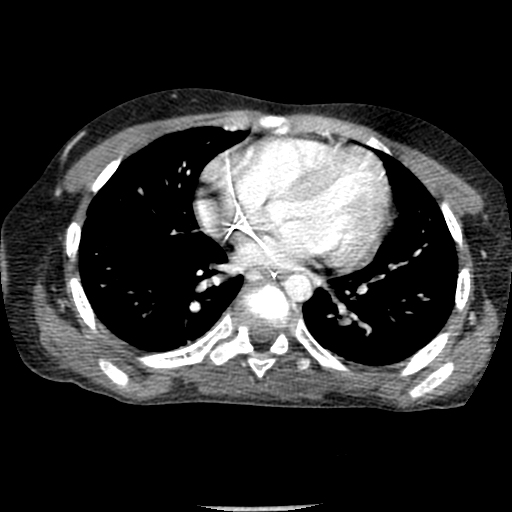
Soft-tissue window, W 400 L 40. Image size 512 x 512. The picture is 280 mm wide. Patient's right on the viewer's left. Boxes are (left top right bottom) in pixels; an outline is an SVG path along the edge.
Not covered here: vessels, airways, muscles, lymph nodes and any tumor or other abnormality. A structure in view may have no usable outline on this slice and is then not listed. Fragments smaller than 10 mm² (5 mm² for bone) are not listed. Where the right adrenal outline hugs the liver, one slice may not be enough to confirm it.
Transverse CT slice, 12-year-old male, with intravenous and oral contrast.
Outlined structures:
Spinal canal: (252 323 271 343). Right lung at outline M203 127L241 131L245 136L212 157L197 178L191 200L197 226L191 231L201 232L214 241L226 259L221 263L211 262L208 268L213 272L200 279L193 290L199 294L238 276L242 280L241 286L213 324L199 336L171 349H142L108 328L96 314L84 289L79 266L80 241L88 208L130 156L168 134Z with a hole M194 297L202 304L197 314H192L187 308Z. The left lung is at outline M379 152L402 164L435 200L454 243L457 277L453 306L440 330L407 357L393 363L372 365L346 359L321 345L308 329L302 307L320 288L330 295L335 304L339 325L348 326L354 322L367 336L372 331L368 323L338 298L329 281L368 265L396 224L398 211Z with a hole M362 282H366L369 288L359 295L355 291Z. The heart is at outline M274 134L344 140L377 156L389 182L393 212L381 243L366 263L337 273L243 263L228 254L201 228L195 213V195L200 176L208 163L244 140Z. Esophagus at (268 269 280 281). Skeleton at (66 223 80 254); outline M72 279L77 280L89 304L93 314V328L84 321L78 311L73 299L72 289L69 285Z; (92 160 119 191); outline M100 361L107 362L122 372L127 377L126 383L124 385L118 384L110 378L100 365Z; outline M227 315H229L231 320L232 328L230 333L225 337L219 338L200 361L165 368L153 367L143 361L144 358L149 356L172 352L194 344L216 327Z; outline M241 326H244L247 331L249 343L252 346V350L250 352H238L219 364L215 363L210 357V354L219 346L233 341L237 337L239 331L238 329Z; (248 358 274 376); (250 284 288 318); (260 116 284 126); (270 335 287 353); outline M299 320L302 321L309 335L323 349L334 357L344 368L343 369H338L335 367L324 365L309 352L295 334V330Z; (367 138 387 150); outline M442 334H447V339L439 353L423 367L412 373L405 375L403 371L409 365L412 358L420 350Z; outline M448 363H450L453 368L451 372L440 383L428 391H425L416 396H412L410 392L413 389L424 382L432 373Z; outline M444 204L447 205L459 226L461 232L460 243L454 238L448 227L442 210V206Z; (456 269 470 308). Outer skin contour at outline M175 88H210L283 103L351 102L399 110L442 129L486 167L499 184L510 212V299L487 364L463 402L454 407L421 411L227 403L138 405L47 379L29 368L20 354L1 300V219L79 129L123 102Z.